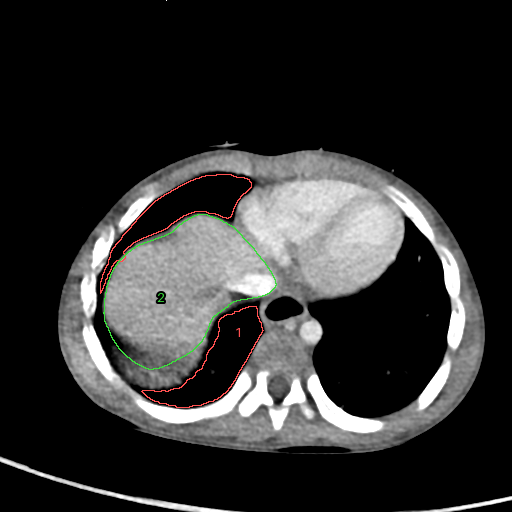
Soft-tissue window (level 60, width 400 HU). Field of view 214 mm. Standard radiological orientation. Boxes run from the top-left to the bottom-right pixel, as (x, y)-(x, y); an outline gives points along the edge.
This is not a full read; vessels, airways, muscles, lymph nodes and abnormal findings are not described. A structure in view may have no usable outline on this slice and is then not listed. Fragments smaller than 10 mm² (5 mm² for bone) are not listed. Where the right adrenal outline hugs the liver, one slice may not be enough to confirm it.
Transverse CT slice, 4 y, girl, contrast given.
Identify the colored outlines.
1: right lung
2: liver
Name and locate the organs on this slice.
- Right lung: outline (216, 174) (231, 174) (247, 178) (251, 182) (251, 187) (237, 201) (231, 216) (226, 218) (214, 213) (195, 211) (184, 215) (167, 228) (134, 242) (123, 252) (125, 258) (113, 264) (100, 293) (100, 281) (110, 252) (136, 219) (155, 200) (178, 186) (201, 176); outline (248, 306) (256, 306) (263, 330) (235, 380) (220, 397) (201, 405) (176, 407) (154, 401) (141, 391) (167, 391) (180, 387) (202, 367) (206, 354) (218, 335) (219, 319)
- Liver: outline (197, 214) (207, 214) (233, 226) (265, 262) (276, 285) (265, 295) (232, 302) (212, 318) (202, 341) (192, 351) (167, 365) (148, 369) (127, 357) (112, 339) (103, 313) (106, 286) (113, 268) (128, 251) (171, 232)
- Heart: outline (302, 178) (334, 178) (356, 183) (382, 194) (399, 210) (404, 224) (399, 247) (385, 268) (364, 286) (326, 298) (299, 295) (279, 282) (271, 267) (241, 231) (235, 210) (252, 189) (268, 182)
- Esophagus: (261, 292)-(307, 327)
- Vertebral canal: (268, 371)-(290, 399)
- Left lung: outline (408, 221) (425, 237) (441, 265) (443, 286) (449, 301) (445, 348) (434, 373) (410, 401) (388, 413) (355, 415) (345, 409) (344, 403) (333, 401) (322, 386) (314, 364) (314, 351) (324, 336) (324, 327) (311, 313) (310, 307) (318, 302) (338, 304) (348, 301) (373, 286) (396, 262) (406, 237)
- Bone: (81, 273)-(95, 315); outline (85, 326) (91, 326) (93, 328) (111, 371) (116, 376) (113, 379) (113, 381) (110, 381) (105, 377) (91, 358) (82, 333); (91, 229)-(113, 268); (119, 195)-(153, 229); outline (243, 372) (248, 375) (250, 379) (250, 386) (242, 394) (234, 406) (228, 412) (221, 415) (204, 417) (192, 422) (166, 422) (149, 414) (141, 408) (135, 400) (139, 397) (151, 404) (175, 409) (188, 410) (203, 408) (222, 399) (233, 388) (239, 376); outline (261, 371) (266, 371) (268, 373) (266, 376) (266, 388) (268, 394) (272, 399) (272, 404) (269, 406) (264, 403) (261, 403) (249, 415) (243, 416) (239, 411) (239, 405) (256, 386) (257, 375); outline (295, 379) (299, 381) (305, 399) (301, 403) (295, 402) (288, 405) (286, 407) (287, 413) (281, 427) (279, 429) (275, 429) (269, 412) (270, 408) (274, 410) (279, 410) (285, 406) (283, 404) (283, 401) (290, 392) (292, 382); (303, 407)-(311, 417); outline (313, 374) (316, 375) (327, 397) (335, 405) (352, 416) (379, 421) (382, 423) (381, 428) (371, 432) (355, 432) (344, 430) (328, 421) (320, 413) (316, 402) (308, 389) (308, 379); outline (390, 187) (404, 195) (420, 211) (432, 230) (434, 244) (421, 231) (412, 218) (389, 195) (393, 193) (389, 189); outline (446, 359) (449, 361) (449, 371) (444, 384) (436, 396) (424, 408) (419, 409) (419, 397); outline (441, 246) (444, 247) (452, 255) (457, 264) (459, 274) (459, 292) (457, 296) (464, 309) (465, 319) (463, 331) (461, 339) (455, 348) (453, 348) (448, 343) (448, 331) (452, 311) (455, 310) (457, 312) (458, 309) (455, 306) (456, 303) (446, 287) (444, 268) (441, 256) (446, 259) (447, 256) (439, 248)
- Body surface (skin): outline (211, 148) (262, 153) (322, 149) (348, 154) (392, 172) (432, 205) (465, 257) (484, 317) (484, 348) (479, 369) (468, 391) (450, 413) (419, 436) (386, 449) (350, 452) (305, 448) (261, 452) (211, 447) (146, 433) (99, 407) (82, 391) (66, 365) (58, 337) (60, 295) (76, 253) (100, 219) (131, 188) (162, 168)